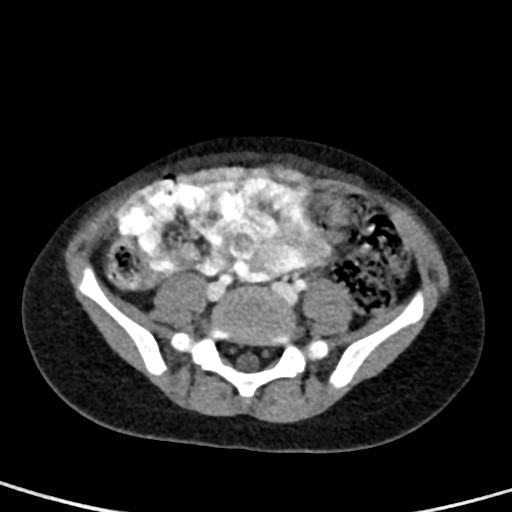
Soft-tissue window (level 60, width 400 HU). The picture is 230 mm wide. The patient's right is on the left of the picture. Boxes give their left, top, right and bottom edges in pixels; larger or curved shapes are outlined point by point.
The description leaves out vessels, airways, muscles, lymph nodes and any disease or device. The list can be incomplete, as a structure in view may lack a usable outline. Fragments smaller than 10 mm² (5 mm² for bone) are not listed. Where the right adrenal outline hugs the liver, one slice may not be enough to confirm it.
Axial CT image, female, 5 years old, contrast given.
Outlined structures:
[{"structure": "large intestine", "location": ["outline (124, 235) (131, 238) (140, 247) (155, 268) (158, 281) (154, 287) (142, 291) (127, 291) (114, 286) (104, 275) (101, 261) (102, 252) (109, 243)", "outline (324, 189) (357, 193) (376, 200) (404, 236) (409, 248) (409, 266) (396, 288) (396, 302) (388, 312) (361, 315) (335, 288) (331, 273) (334, 248) (313, 231) (303, 212) (309, 196)"], "area": "22.5 cm²"},
{"structure": "small intestine", "location": ["outline (269, 162) (302, 172) (315, 181) (315, 188) (304, 199) (300, 209) (310, 230) (331, 246) (332, 256) (327, 264) (285, 271) (263, 282) (241, 281) (228, 271) (203, 274) (183, 269) (163, 273) (133, 237) (119, 232) (114, 214) (118, 205) (163, 172) (260, 166)"], "area": "38.3 cm²"},
{"structure": "bones", "location": ["outline (87, 268) (92, 272) (97, 285) (107, 300) (122, 314) (147, 330) (153, 337) (165, 366) (165, 369) (161, 373) (155, 374) (148, 370) (138, 347) (128, 332) (95, 300) (80, 290) (79, 287) (84, 276) (84, 271)", "outline (179, 333) (185, 334) (189, 338) (191, 345) (210, 339) (220, 361) (237, 372) (253, 374) (271, 369) (279, 362) (289, 346) (294, 347) (301, 353) (304, 358) (304, 366) (301, 371) (292, 377) (282, 376) (271, 379) (259, 385) (252, 395) (243, 396) (238, 388) (225, 377) (216, 371) (204, 369) (200, 364) (196, 363) (190, 350) (175, 347) (172, 343) (172, 338)", "left=213, top=330, right=227, bottom=337", "left=278, top=337, right=286, bottom=341", "left=310, top=341, right=327, bottom=357", "outline (418, 294) (421, 295) (423, 302) (420, 318) (415, 322) (401, 327) (378, 343) (362, 360) (351, 379) (345, 385) (336, 387) (330, 381) (330, 378) (345, 351) (353, 343) (377, 332) (391, 323) (405, 310)"]},
{"structure": "skin surface", "location": ["outline (249, 134) (291, 136) (323, 142) (372, 162) (422, 201) (443, 222) (467, 256) (479, 284) (484, 307) (485, 331) (479, 361) (469, 381) (453, 400) (428, 422) (403, 437) (368, 449) (329, 454) (260, 452) (145, 439) (110, 430) (85, 418) (51, 389) (38, 370) (24, 336) (22, 294) (34, 260) (60, 222) (89, 196) (173, 146) (208, 136)"]}]